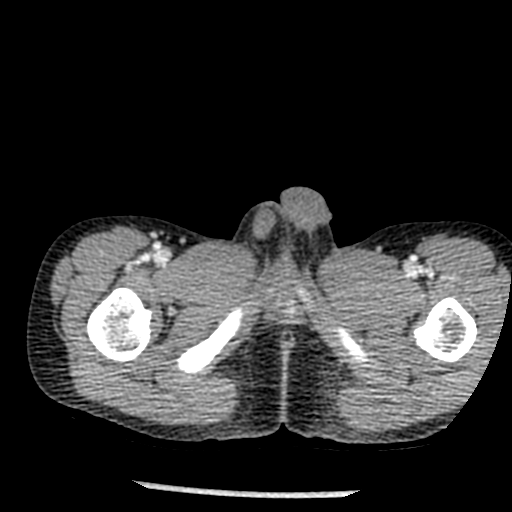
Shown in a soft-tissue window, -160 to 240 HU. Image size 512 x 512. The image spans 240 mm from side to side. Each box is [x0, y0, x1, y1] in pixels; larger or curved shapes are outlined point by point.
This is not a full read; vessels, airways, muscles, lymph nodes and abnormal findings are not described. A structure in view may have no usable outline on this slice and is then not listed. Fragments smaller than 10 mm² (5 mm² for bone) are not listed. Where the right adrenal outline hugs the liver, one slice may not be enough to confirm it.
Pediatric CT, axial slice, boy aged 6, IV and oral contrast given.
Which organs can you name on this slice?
Right proximal femur, gonads (testes) and left proximal femur.
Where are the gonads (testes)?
At [252, 208, 277, 237]; [296, 219, 315, 230].
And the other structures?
- Right proximal femur: outline 118,287 133,292 151,311 149,342 141,352 127,361 115,360 105,355 92,342 87,330 92,312
- Left proximal femur: outline 444,298 456,300 471,316 476,325 476,336 470,348 461,357 452,361 440,360 426,350 417,338 418,330 429,312
- Other bones: outline 238,308 241,311 239,325 234,334 219,352 198,371 187,372 180,369 177,360 182,354 188,349 207,339 228,315; [338, 329, 365, 361]
- Skin surface: outline 299,187 312,190 323,199 336,235 347,242 396,224 447,220 482,224 510,237 510,304 477,383 455,415 440,430 414,441 379,445 335,443 288,432 233,441 176,442 141,435 72,409 55,401 40,388 28,361 28,310 41,262 52,243 65,230 91,218 131,215 157,218 202,234 222,236 231,232 256,205